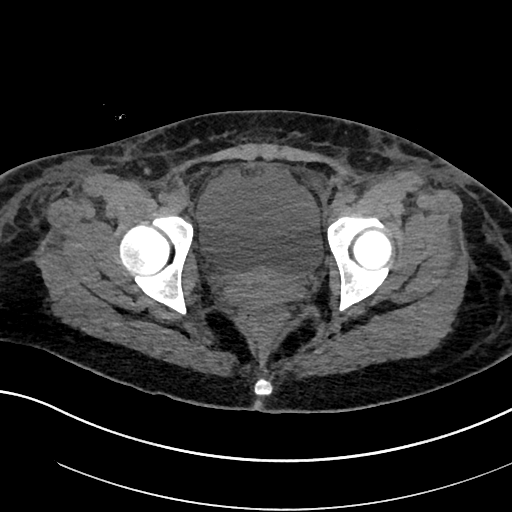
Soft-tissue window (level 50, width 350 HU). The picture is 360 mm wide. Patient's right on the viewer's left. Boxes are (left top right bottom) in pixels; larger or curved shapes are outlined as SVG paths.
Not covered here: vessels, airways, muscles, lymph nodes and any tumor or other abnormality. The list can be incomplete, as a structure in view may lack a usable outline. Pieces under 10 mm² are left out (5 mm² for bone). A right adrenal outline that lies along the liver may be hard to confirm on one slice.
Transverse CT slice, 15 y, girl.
On this slice:
The small bowel is at (183 214 192 222). Bladder: outline M310 228H315L320 233L322 256L318 266L308 275H295L265 263L253 264L229 273H216L208 271L202 261L200 235L203 231L233 238L265 239L285 237Z; (243 167 263 179); area 22.3 cm². The rectum is at (238 308 290 343); area 6.1 cm². Uterus with cervix at outline M256 265L271 266L291 276L301 278L305 284L304 299L302 301H287L265 311H250L229 305L223 294L225 282L237 272Z; area 14.4 cm². Head of the right femur at (119 224 169 276); area 10.2 cm². Head of the left femur at (353 230 392 269); area 6.1 cm². Remaining bones at outline M170 216L181 218L192 228V238L185 256L180 278L185 313H181L154 299L135 280L137 276H152L174 261L176 255L175 245L169 236L153 223L157 218Z; (256 380 270 393); outline M342 217L375 218L383 226L366 227L356 233L347 246V255L358 266L360 265L369 270H376L384 266L388 271L383 281L369 295L341 310V277L328 241V228Z. Body surface (skin): outline M230 110H295L372 126L422 146L510 203L511 356L440 389L393 403L340 413H264L200 407L145 393L73 365L47 351L1 341V173L37 158L95 148L194 116Z.